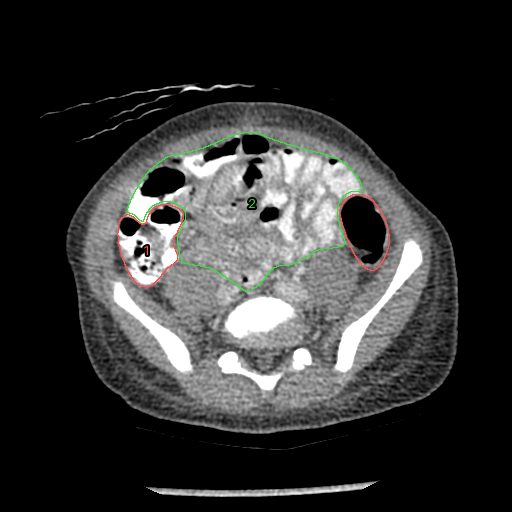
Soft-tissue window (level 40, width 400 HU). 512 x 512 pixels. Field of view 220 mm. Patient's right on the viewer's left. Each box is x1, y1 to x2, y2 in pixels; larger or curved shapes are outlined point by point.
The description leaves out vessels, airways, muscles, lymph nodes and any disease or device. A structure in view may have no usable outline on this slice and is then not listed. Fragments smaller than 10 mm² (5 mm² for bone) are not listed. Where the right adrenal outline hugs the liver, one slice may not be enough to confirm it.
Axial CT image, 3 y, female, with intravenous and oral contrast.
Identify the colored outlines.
1: large bowel
2: small bowel
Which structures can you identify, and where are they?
- Large bowel: outline [160, 204, 170, 204, 183, 213, 183, 219, 173, 239, 177, 260, 152, 285, 145, 287, 133, 280, 124, 264, 118, 244, 118, 223, 121, 217, 129, 214, 143, 224, 150, 211]; outline [352, 194, 362, 194, 372, 199, 387, 224, 389, 234, 388, 248, 382, 262, 374, 270, 365, 268, 358, 261, 348, 243, 342, 226, 339, 209, 344, 200]; area 12.1 cm²
- Small bowel: outline [243, 132, 257, 132, 338, 158, 353, 171, 362, 186, 361, 192, 347, 193, 338, 204, 337, 216, 345, 241, 342, 246, 319, 249, 295, 263, 274, 267, 259, 285, 248, 291, 211, 268, 181, 261, 177, 236, 185, 212, 179, 205, 169, 201, 157, 203, 148, 210, 143, 221, 126, 211, 138, 184, 159, 161]; area 41.7 cm²
- Bone: outline [117, 282, 120, 282, 123, 285, 132, 301, 147, 316, 173, 333, 183, 343, 189, 355, 189, 363, 191, 366, 190, 370, 180, 371, 177, 369, 169, 360, 160, 343, 149, 329, 114, 300, 114, 285]; outline [230, 351, 236, 354, 238, 359, 237, 360, 241, 367, 249, 372, 255, 373, 260, 376, 270, 376, 279, 374, 280, 375, 273, 387, 271, 389, 262, 389, 252, 378, 247, 375, 242, 373, 226, 373, 222, 371, 222, 368, 218, 364, 218, 360, 222, 355]; outline [257, 297, 272, 297, 279, 299, 288, 304, 293, 309, 294, 314, 267, 331, 250, 332, 242, 337, 235, 336, 226, 328, 225, 324, 229, 315, 244, 302]; x1=292 y1=348 x2=311 y2=369; outline [411, 240, 418, 246, 421, 252, 421, 262, 367, 325, 355, 350, 351, 366, 345, 371, 336, 369, 338, 350, 343, 332, 353, 322, 367, 313, 381, 299, 396, 273, 405, 243]
- Body surface (skin): outline [227, 100, 294, 104, 338, 120, 362, 138, 442, 224, 451, 243, 456, 267, 458, 339, 449, 373, 430, 394, 390, 411, 328, 427, 271, 434, 238, 434, 146, 415, 121, 399, 97, 375, 84, 346, 76, 291, 66, 254, 66, 238, 72, 217, 95, 182, 137, 139, 176, 114]